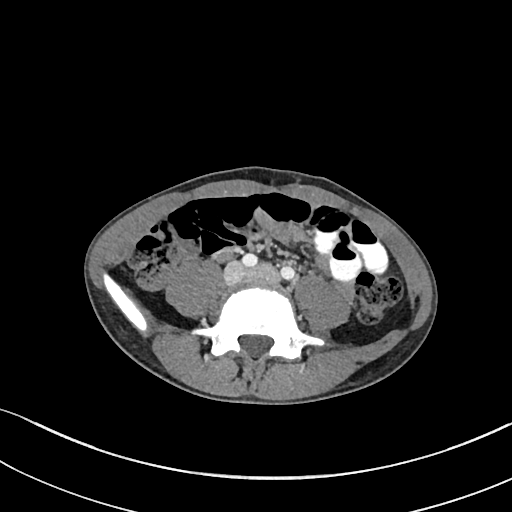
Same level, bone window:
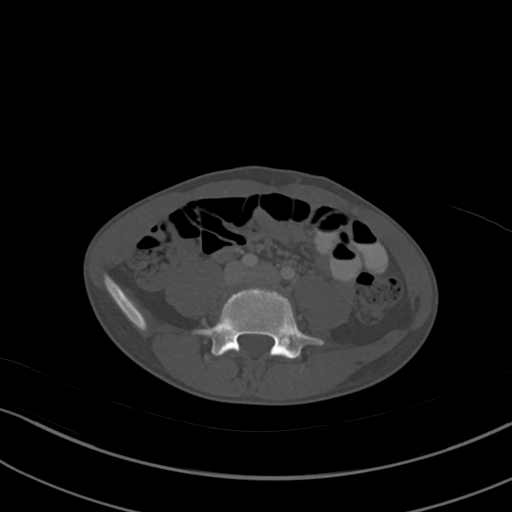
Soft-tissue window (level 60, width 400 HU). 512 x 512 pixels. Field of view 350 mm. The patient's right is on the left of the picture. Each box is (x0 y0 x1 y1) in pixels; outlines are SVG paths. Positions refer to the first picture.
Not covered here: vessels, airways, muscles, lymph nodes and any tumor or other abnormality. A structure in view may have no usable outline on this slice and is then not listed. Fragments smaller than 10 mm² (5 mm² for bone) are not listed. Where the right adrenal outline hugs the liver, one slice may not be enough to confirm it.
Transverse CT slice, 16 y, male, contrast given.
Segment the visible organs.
Small intestine: outline M267 191L337 206L364 221L385 248L388 257L386 271L378 274L361 269L353 280L350 304L312 268L314 252L310 248L289 246L271 236L258 237L238 257L222 263L201 255H182L167 213L193 198Z
Large intestine: outline M162 218H165L169 223L171 233L180 253V260L165 286L159 291L149 292L141 289L136 284L133 279V270L127 266L126 259L137 240Z; (353 270 403 325)
Bones: outline M104 275L108 276L120 288L139 311L145 321V329H140L117 304L106 287L104 282Z; outline M250 288L275 291L287 298L297 328L303 334L318 338L323 343H306L302 346L300 354L290 359L269 354L274 344L272 337L243 333L237 337L240 348L238 351L228 350L221 355H214L211 352L212 338L193 332L212 328L219 321L222 308L230 296Z
Skin surface: outline M248 166L291 170L331 180L382 211L417 244L435 279L437 306L422 344L396 371L362 389L318 401L289 405L232 403L189 393L157 377L131 359L107 334L94 312L84 279L86 253L99 230L123 210L171 186L204 174Z